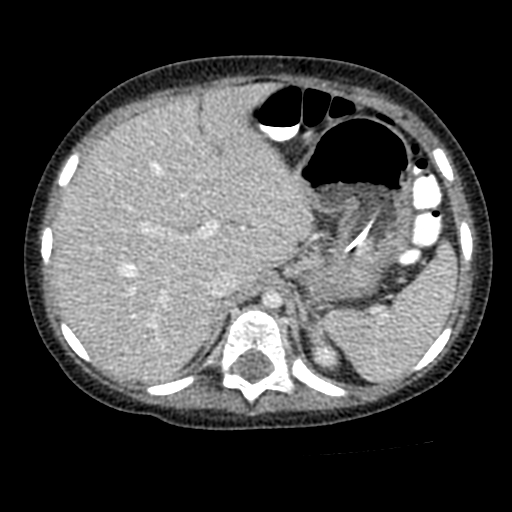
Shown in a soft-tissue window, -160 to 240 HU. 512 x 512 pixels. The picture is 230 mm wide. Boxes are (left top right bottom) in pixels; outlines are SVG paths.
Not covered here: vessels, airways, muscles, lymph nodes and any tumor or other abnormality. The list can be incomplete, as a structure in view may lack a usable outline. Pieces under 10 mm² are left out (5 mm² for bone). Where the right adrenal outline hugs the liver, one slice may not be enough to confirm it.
Axial CT, male aged 3, with intravenous and oral contrast.
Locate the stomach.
Outline M355 116L372 118L387 125L407 145L411 166L408 235L405 246L391 259L371 295L320 303L303 288L301 279L326 263V253L345 210L325 213L313 209L295 173L301 159L326 127Z.
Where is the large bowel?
Outline M286 84H301L335 92L359 102L364 108L357 113L332 119L319 129L303 131L286 143L275 144L252 127L250 114L260 101Z; (373 112 396 125); outline M412 141L423 154L441 188L442 218L437 241L428 252L418 262L401 266L396 259L406 249L411 225Z.
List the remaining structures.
- Liver: outline M265 82L280 83L251 105L244 115V123L286 170L305 197L312 217L309 233L272 269L222 304L200 348L176 375L151 383L120 382L108 377L93 363L83 343L62 321L50 280L54 224L70 180L91 148L128 118L211 90Z
- Vertebral canal: outline M248 353H259L266 358L270 364V370L267 375L258 381H251L244 378L237 370L236 365L238 360Z
- Pancreas: outline M314 251L317 252L324 259V262L322 264L311 269H307L297 278H288L284 275L283 269L286 265Z
- Left adrenal: (296 296 319 321)
- Left kidney: outline M311 324H316L322 328L327 340L339 354L341 364L335 372H330L321 368L314 361L307 338L308 327Z
- Spleen: outline M444 240L454 250L457 271L454 300L443 327L410 373L387 382L367 379L352 366L333 341L324 325V318L344 309L371 315L387 309L425 269Z
- Bone: (41 228 52 262); (59 155 78 185); (62 324 89 359); (148 377 193 395); outline M250 310L263 312L276 323L287 376L291 382L290 389L286 391L266 388L251 400L238 387L225 386L223 383L225 375L222 371L224 349L228 342L230 328L242 314Z with a hole M252 346H257L274 365V370L267 377L254 384L235 375L230 365L241 353Z; outline M298 359L314 375L342 389L344 393L342 395H329L310 387L305 382L299 379L293 373L292 369L294 362Z; outline M446 329H449L450 332L448 339L441 350L431 361L416 369L415 368L429 348Z; (433 149 452 180); (460 223 472 259)
- Body surface (skin): outline M229 55L328 58L380 72L421 98L463 150L478 180L489 218L491 282L481 323L467 352L444 379L423 393L378 413L330 425L229 431L193 429L122 411L98 401L65 374L46 347L28 302L24 240L34 193L54 151L77 120L99 98L124 81L174 62Z